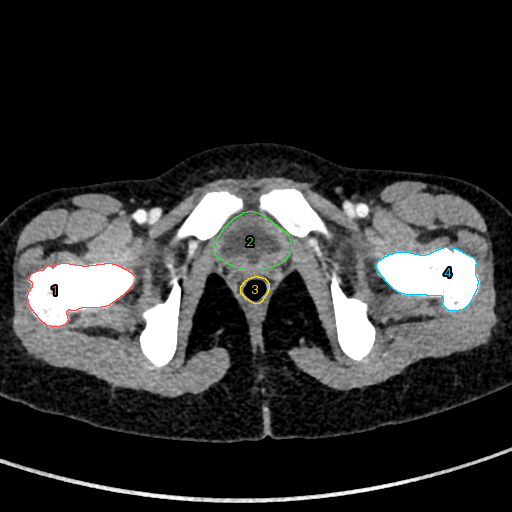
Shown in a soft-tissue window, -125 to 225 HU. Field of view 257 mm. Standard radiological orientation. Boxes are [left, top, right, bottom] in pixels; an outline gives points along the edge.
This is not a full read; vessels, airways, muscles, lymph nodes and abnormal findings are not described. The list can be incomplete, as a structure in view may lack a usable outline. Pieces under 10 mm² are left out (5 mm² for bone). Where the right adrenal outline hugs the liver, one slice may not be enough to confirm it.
Axial CT image, 9 y, female, contrast given.
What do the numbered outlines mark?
1: upper right femur
2: bladder
3: rectum
4: upper left femur
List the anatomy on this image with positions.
- Bladder: outline 247,211 254,211 265,216 288,234 291,250 284,261 263,269 242,269 226,263 215,255 214,243 223,228 233,218
- Rectum: outline 254,276 265,278 269,283 268,292 263,300 259,303 253,303 249,301 240,293 240,286 242,283 248,278
- Upper right femur: outline 59,263 83,266 112,263 131,272 135,281 123,295 109,305 69,309 66,312 68,320 65,324 50,326 42,322 28,304 27,294 32,286 28,278 31,273 42,270 47,265 54,266
- Upper left femur: outline 443,247 456,248 476,261 477,289 469,304 463,309 446,309 440,295 400,293 384,280 376,268 377,261 388,254 410,252 424,255
- Remaining bones: outline 174,284 179,288 179,310 177,316 175,350 166,363 157,366 145,355 140,344 140,337 146,327 144,314 151,308 164,303 169,297; outline 211,192 227,192 238,198 241,205 226,218 212,236 206,239 201,239 194,235 181,236 179,232 186,220 202,199; outline 273,190 296,190 299,192 317,215 324,229 313,229 302,236 295,235 288,231 260,204 261,198; outline 333,280 337,282 340,290 347,298 356,299 365,305 366,317 374,329 373,344 369,351 360,359 354,359 349,356 339,343 332,300
- Body surface (skin): outline 243,143 284,144 357,168 451,176 478,186 509,206 510,388 438,415 358,435 218,445 165,443 125,437 1,399 1,217 48,190 147,178 204,150